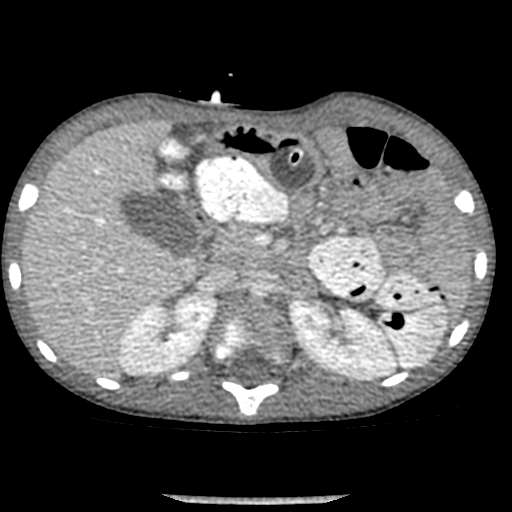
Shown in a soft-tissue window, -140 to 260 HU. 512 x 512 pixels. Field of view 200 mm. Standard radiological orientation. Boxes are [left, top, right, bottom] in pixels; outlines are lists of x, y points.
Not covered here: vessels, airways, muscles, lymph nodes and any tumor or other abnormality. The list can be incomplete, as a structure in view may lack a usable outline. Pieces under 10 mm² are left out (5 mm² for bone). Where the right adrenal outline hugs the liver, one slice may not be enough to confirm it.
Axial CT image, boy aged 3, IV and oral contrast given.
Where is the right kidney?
Outline 194,291 209,294 217,300 213,320 194,356 179,367 158,375 135,377 126,373 117,355 120,336 126,324 147,308 161,306 172,310 182,295.
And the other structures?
- Vertebral canal: outline 249,350 255,350 260,352 265,356 268,362 267,378 262,383 254,386 248,386 240,383 236,380 231,371 232,362 236,356 242,352
- Liver: outline 158,118 170,119 171,127 154,148 155,187 153,190 129,189 122,192 114,210 121,223 137,237 173,256 193,258 196,276 162,302 141,307 125,321 115,343 115,360 121,378 96,377 62,360 32,320 21,270 24,230 46,174 74,145 98,130
- Gallbladder: outline 131,191 161,196 184,209 195,221 200,231 200,240 195,252 190,256 177,255 133,231 118,213 121,196
- Spleen: outline 460,251 466,252 470,258 471,285 461,315 456,321 451,323 445,294 434,278 432,269 435,263 444,256
- Stomach: outline 232,122 295,130 305,135 314,143 323,158 320,175 310,185 290,193 281,190 243,155 233,152 204,153 203,146 208,134 213,129
- Pancreas: [222, 225, 255, 245]
- Duodenum: outline 194,206 199,207 220,227 220,238 230,247 260,246 282,251 293,248 302,250 317,292 310,295 299,294 293,291 278,273 263,268 234,268 216,264 204,273 199,272 197,258 202,240 202,229 190,212
- Small bowel: outline 332,116 353,116 374,122 409,138 422,149 447,180 467,230 468,248 438,257 425,277 404,267 390,270 373,236 353,232 337,221 324,221 318,226 317,233 305,242 283,236 279,228 288,218 291,197 310,188 325,170 325,157 313,129
- Large bowel: outline 169,134 194,148 189,159 192,166 209,155 235,154 245,158 275,188 287,194 286,219 273,226 231,220 218,223 203,209 192,191 158,187 157,172 161,159 156,148; outline 345,235 374,239 388,273 403,269 433,281 443,294 447,312 445,333 437,353 424,367 416,370 399,367 396,350 376,321 384,310 381,305 370,299 351,302 335,297 315,277 309,264 312,247 325,238
- Left kidney: outline 294,300 306,300 321,306 335,333 344,328 340,315 344,307 363,314 389,343 395,357 396,370 385,377 361,380 317,366 292,329 288,305
- Bone: [9, 263, 20, 288]; [18, 184, 38, 210]; [38, 340, 56, 361]; [97, 378, 119, 389]; [171, 373, 187, 380]; [216, 325, 236, 358]; outline 225,381 238,384 247,390 256,388 264,384 271,383 277,386 277,391 266,396 258,404 255,413 247,415 241,411 235,396 223,387 222,384; [382, 372, 407, 386]; [449, 321, 468, 345]; [455, 190, 473, 213]; [474, 252, 486, 278]
- Body surface (skin): outline 336,91 360,91 381,96 421,116 456,147 484,196 495,241 491,296 473,343 444,378 409,401 366,418 328,423 225,426 117,413 70,392 37,364 1,302 4,298 0,242 5,217 1,217 1,213 28,160 51,130 95,102 127,93 218,97 251,108 278,109